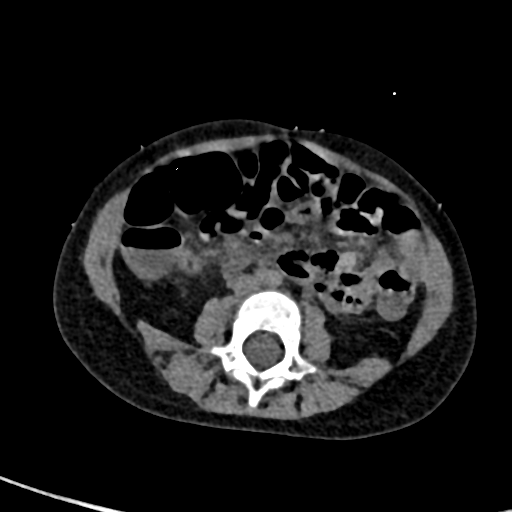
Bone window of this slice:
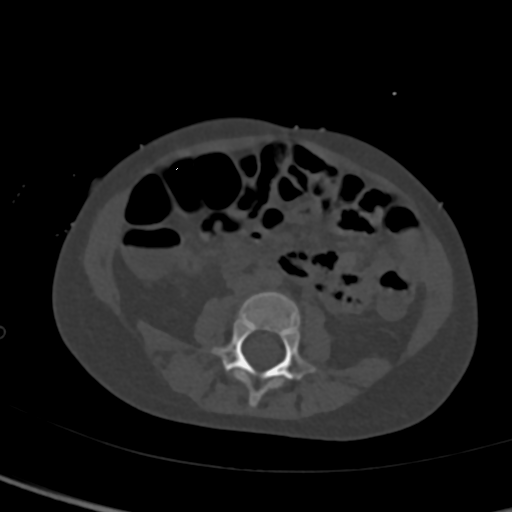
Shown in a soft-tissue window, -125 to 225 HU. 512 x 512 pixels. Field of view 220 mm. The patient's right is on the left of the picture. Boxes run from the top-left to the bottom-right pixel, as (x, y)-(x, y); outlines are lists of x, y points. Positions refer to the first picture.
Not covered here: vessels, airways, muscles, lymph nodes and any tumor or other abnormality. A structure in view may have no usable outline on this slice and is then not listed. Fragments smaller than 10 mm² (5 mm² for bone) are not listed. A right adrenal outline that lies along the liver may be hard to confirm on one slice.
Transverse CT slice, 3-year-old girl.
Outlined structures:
Small intestine at outline (278, 138) (295, 141) (382, 186) (404, 201) (416, 213) (424, 230) (423, 278) (417, 280) (395, 266) (387, 267) (376, 278) (372, 309) (339, 316) (327, 310) (306, 288) (270, 265) (256, 264) (236, 272) (224, 272) (214, 267) (201, 275) (189, 276) (178, 266) (185, 241) (179, 228) (170, 223) (136, 226) (123, 221) (122, 209) (131, 188) (152, 169) (190, 154) (244, 148). Large intestine: outline (160, 225) (169, 225) (177, 229) (182, 236) (182, 246) (172, 270) (160, 279) (146, 282) (136, 277) (125, 264) (120, 253) (121, 233) (129, 227) (150, 228); (375, 268)-(415, 320). Right kidney at (200, 276)-(208, 283). Bones at outline (263, 292) (281, 294) (296, 306) (299, 315) (297, 353) (300, 358) (307, 360) (314, 370) (298, 379) (284, 378) (280, 385) (268, 388) (252, 406) (249, 402) (248, 386) (234, 375) (232, 368) (226, 370) (222, 357) (212, 350) (224, 348) (231, 342) (234, 323) (243, 304) (250, 297) with a hole (255, 329) (276, 331) (285, 346) (284, 358) (259, 375) (241, 350) (243, 340). Skin surface at outline (219, 119) (256, 120) (287, 129) (334, 132) (359, 140) (403, 167) (445, 211) (461, 240) (469, 264) (476, 300) (476, 334) (471, 356) (459, 380) (446, 398) (425, 417) (394, 431) (346, 440) (185, 423) (149, 413) (121, 399) (101, 384) (72, 353) (56, 321) (53, 284) (64, 241) (90, 191) (108, 172) (147, 144) (182, 128).